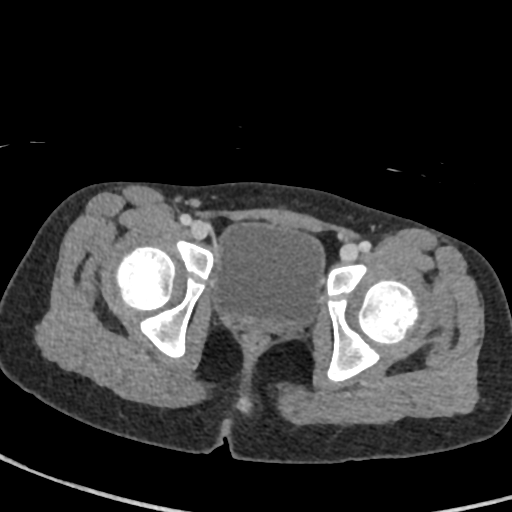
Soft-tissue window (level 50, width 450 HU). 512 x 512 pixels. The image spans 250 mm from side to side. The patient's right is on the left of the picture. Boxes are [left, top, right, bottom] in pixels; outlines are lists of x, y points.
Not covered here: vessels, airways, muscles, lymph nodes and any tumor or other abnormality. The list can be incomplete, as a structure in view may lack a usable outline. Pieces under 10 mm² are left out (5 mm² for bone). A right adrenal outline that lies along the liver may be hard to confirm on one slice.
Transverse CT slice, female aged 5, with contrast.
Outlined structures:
Right proximal femur: outline 148,247 157,249 168,256 173,264 174,275 171,292 166,301 157,307 143,309 124,300 118,288 116,271 124,256 134,250
Urinary bladder: outline 237,223 262,223 295,230 312,236 320,243 323,267 319,278 318,306 309,321 245,321 216,310 214,285 219,242 224,231
Rectum: [241, 332, 269, 361]
Uterus and cervix: [244, 323, 281, 332]
Left proximal femur: outline 383,281 397,282 407,287 412,292 418,309 417,316 405,335 392,342 374,339 366,333 359,321 360,308 366,293 372,286
Other bones: outline 189,280 201,284 203,288 191,309 187,321 184,351 180,356 172,357 163,352 143,332 141,324 144,320 179,305 186,295; [177, 241, 213, 278]; [328, 265, 365, 296]; outline 340,300 345,302 343,316 348,327 377,354 378,358 373,364 358,373 346,379 335,381 328,375 334,350 334,327 328,305 331,301
Outer skin contour: outline 116,181 181,185 263,182 312,188 408,218 466,243 488,262 510,298 510,424 487,439 441,453 400,459 297,465 246,461 223,451 186,453 148,445 84,424 36,399 1,376 1,289 44,221 62,201 86,186